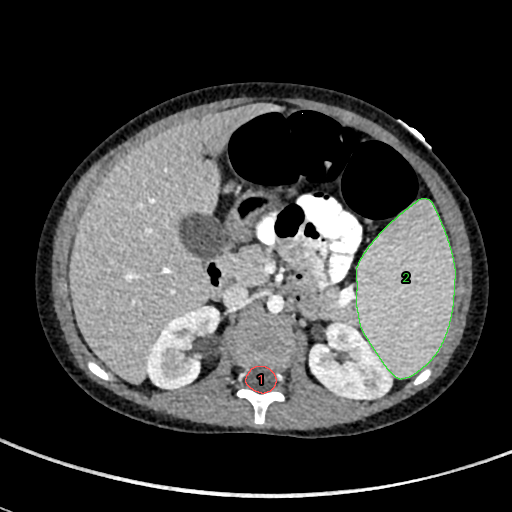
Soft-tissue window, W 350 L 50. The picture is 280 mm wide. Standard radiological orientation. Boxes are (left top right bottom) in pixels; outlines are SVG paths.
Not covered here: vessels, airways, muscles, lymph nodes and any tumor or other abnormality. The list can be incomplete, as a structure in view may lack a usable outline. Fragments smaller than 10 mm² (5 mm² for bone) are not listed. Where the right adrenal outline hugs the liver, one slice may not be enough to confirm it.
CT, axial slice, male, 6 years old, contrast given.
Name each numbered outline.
1: spinal canal
2: spleen
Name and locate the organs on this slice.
| Label | Position |
|---|---|
| Spinal canal | (245 366 276 393) |
| Liver | outline M261 102L283 109L261 111L233 127L222 150L214 155L220 178L213 209H187L173 225L179 248L201 264L208 284V298L203 304L163 324L147 356L144 378L139 383H132L117 375L92 350L76 320L70 295L69 268L83 212L105 175L141 144L191 120Z; about 78.6 cm² on this slice |
| Gallbladder | (175 210 229 259); about 6.0 cm² on this slice |
| Spleen | outline M421 198L432 202L449 242L455 268L453 306L447 332L436 354L416 373L399 379L383 364L360 327L356 307V267L378 234Z; about 39.3 cm² on this slice |
| Stomach | outline M250 190H264L271 192L277 195L279 200L255 221L253 225V237L244 243H236L222 226L233 202L240 195Z; about 5.2 cm² on this slice |
| Pancreas | (235 244 270 286); outline M331 286L338 287V303L342 309L344 310L350 304L354 308L357 318V327H354L341 321L327 319L321 316L320 310L325 300L324 290Z; about 6.0 cm² on this slice |
| Duodenum | (204 253 235 301); about 3.0 cm² on this slice |
| Small intestine | outline M310 190L327 192L358 219L362 229L345 276L323 288V302L314 320L298 310L290 294L294 274L287 262L255 234L256 223L262 216L279 203Z; about 23.8 cm² on this slice |
| Large intestine | outline M301 109L323 112L343 122L355 133L356 145L367 140H380L396 149L417 175V196L395 216L376 221L358 216L344 203L339 191L341 174L326 187H318L306 180L266 187L249 183L233 173L226 158V145L239 124L264 112L290 113Z; about 39.2 cm² on this slice |
| Right kidney | outline M207 305L213 306L218 311L217 327L210 335L198 336L190 349L181 351L185 358L200 356V369L197 376L191 382L176 388H163L156 385L150 379L147 363L162 328L169 320Z; about 10.6 cm² on this slice |
| Left kidney | outline M335 322L354 328L391 376L390 388L380 397L350 398L338 395L327 388L310 370L308 361L310 349L315 344L327 343L326 328Z; about 12.8 cm² on this slice |
| Skeleton | (89 363 107 379); outline M241 389H248L261 395L276 391L279 392L284 398L282 401H272L265 410L263 422L256 423V411L254 406L248 399L245 397L241 398L237 394L238 391Z; (414 370 429 384) |
| Outer skin contour | outline M238 82L304 84L338 91L372 104L409 125L424 138L471 205L487 259L488 297L483 327L469 361L456 379L435 400L401 421L367 433L322 439L259 433H179L160 429L121 415L92 398L68 375L46 339L36 304V255L46 216L65 181L104 139L142 112L186 92Z |